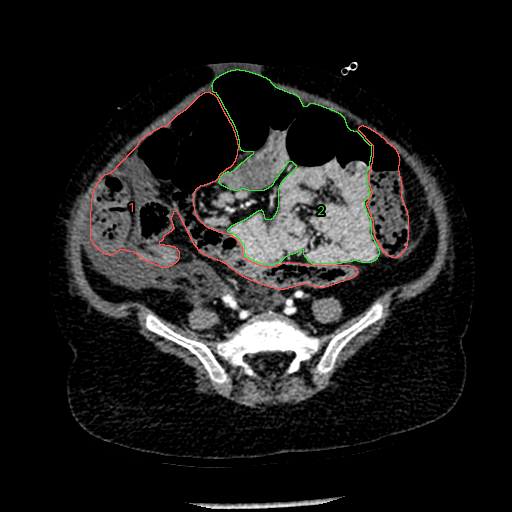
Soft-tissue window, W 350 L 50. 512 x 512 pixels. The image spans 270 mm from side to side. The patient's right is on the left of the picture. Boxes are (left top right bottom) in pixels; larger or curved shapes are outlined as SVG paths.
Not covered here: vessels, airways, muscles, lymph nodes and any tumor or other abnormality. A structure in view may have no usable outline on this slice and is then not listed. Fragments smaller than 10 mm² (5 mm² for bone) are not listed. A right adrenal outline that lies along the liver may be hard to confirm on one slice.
CT, axial slice, 2 y, boy, contrast-enhanced.
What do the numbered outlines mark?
1: large intestine
2: small intestine
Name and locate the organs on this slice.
- Large intestine: outline M204 92L217 97L233 127L238 149L230 167L215 181L195 190L193 205L197 217L209 228L235 237L242 246L243 256L257 264L350 265L358 271L355 276L324 287L303 283L279 289L258 283L198 250L176 211L171 217L174 228L159 242L174 246L179 251L178 260L168 267L151 263L124 249L105 254L92 243L91 198L99 179L112 171L141 138L165 126Z; outline M361 125L383 137L396 149L399 156L401 196L408 215V239L404 251L397 257L387 255L374 236L373 221L366 205L372 192L368 175L373 146L358 130Z
- Small intestine: outline M235 69L266 77L276 87L296 94L304 106L315 103L340 113L347 126L371 145L366 172L370 192L364 205L371 221V234L379 250L375 260L311 263L302 249L275 264L259 263L245 256L244 246L227 229L261 209L266 219L272 218L278 206L279 185L296 166L289 161L273 184L264 190H233L218 182L223 173L232 171L253 153L240 149L235 127L212 91L211 85L216 77Z
- Bones: outline M148 316L154 317L174 333L189 340L202 343L210 351L214 359L222 369L225 379L223 381H213L209 376L205 365L196 354L187 347L164 335L151 330L146 324Z; outline M270 311L294 321L305 337L317 341V347L314 350L306 346L304 349L309 356L302 359L297 368L291 372L289 371L290 366L297 355L293 350L260 349L255 352H246L241 356V360L251 370L252 373L249 374L243 365L234 363L230 355H223L225 351L218 346L225 342L227 338L225 334L236 332L250 318L262 313L267 314Z; outline M376 305L381 306L380 316L363 327L341 348L339 353L333 360V365L330 370L325 373L321 372L319 369L320 358L324 354L334 337L356 324L366 316Z
- Skin surface: outline M198 65L235 68L299 65L345 76L391 109L443 166L467 216L475 270L473 304L465 335V382L458 400L443 417L418 429L354 447L219 461L166 457L127 449L92 436L77 422L67 397L70 353L56 321L48 279L50 237L58 205L84 152L114 113L153 82Z